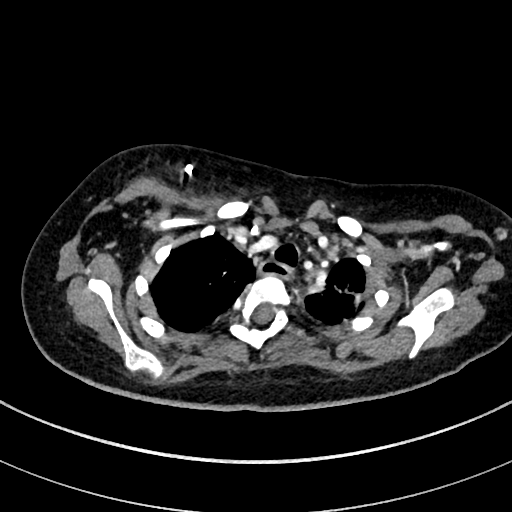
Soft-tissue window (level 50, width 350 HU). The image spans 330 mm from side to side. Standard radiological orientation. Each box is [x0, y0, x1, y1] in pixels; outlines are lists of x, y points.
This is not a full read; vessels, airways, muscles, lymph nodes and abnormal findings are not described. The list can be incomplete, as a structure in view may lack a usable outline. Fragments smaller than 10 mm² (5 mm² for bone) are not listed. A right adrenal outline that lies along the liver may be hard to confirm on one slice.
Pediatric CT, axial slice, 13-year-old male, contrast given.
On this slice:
Right lung: outline 216,234 249,261 254,271 253,279 243,286 228,307 206,324 193,331 182,331 161,316 152,295 152,284 172,252. Spinal canal at [253, 304, 273, 324]. Esophagus at [259, 260, 291, 278]. Left lung at outline 344,258 356,260 362,267 365,275 363,289 354,295 354,301 360,308 352,317 345,318 338,323 328,324 315,318 307,311 305,299 325,289 326,280 331,268. The bones are at outline 91,279 102,280 109,286 111,292 112,310 117,322 125,334 138,348 149,352 159,362 161,366 161,372 158,375 156,375 148,367 142,366 136,369 132,369 126,364 126,353 121,336 103,299 88,287 88,283; [135, 276, 147, 295]; [141, 317, 163, 337]; [155, 245, 171, 263]; [200, 226, 214, 236]; [217, 202, 247, 217]; outline 279,311 283,311 287,318 287,321 273,335 267,337 258,348 234,335 230,329 233,325 236,324 243,326 248,331 253,329 259,331 266,330 272,324 276,314; outline 267,277 276,278 281,281 285,292 289,298 289,301 288,303 273,303 268,300 263,300 257,304 246,320 242,311 245,305 246,298 251,290 251,287 257,281; [338, 217, 361, 236]; [353, 317, 372, 330]; [357, 254, 370, 265]; [375, 290, 388, 306]; outline 443,288 448,290 451,294 453,298 453,304 448,309 441,311 435,317 433,331 422,343 416,353 410,357 410,352 415,343 415,332 411,326 399,325 399,322 428,296. Skin surface at outline 161,142 207,148 296,174 362,183 439,184 465,190 486,200 511,217 510,339 453,375 420,389 374,401 307,411 224,412 152,405 106,393 69,376 43,355 28,329 21,297 26,259 49,218 96,167 128,148.